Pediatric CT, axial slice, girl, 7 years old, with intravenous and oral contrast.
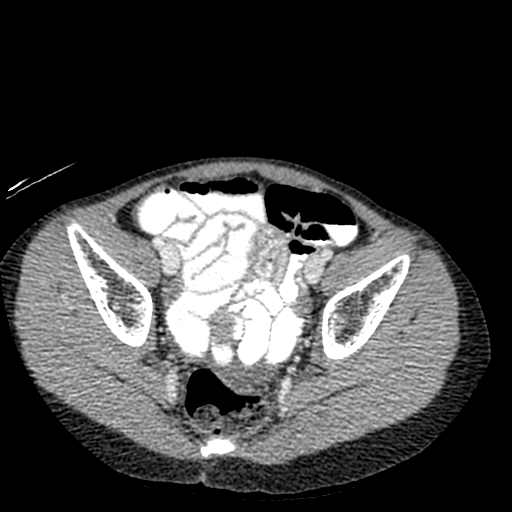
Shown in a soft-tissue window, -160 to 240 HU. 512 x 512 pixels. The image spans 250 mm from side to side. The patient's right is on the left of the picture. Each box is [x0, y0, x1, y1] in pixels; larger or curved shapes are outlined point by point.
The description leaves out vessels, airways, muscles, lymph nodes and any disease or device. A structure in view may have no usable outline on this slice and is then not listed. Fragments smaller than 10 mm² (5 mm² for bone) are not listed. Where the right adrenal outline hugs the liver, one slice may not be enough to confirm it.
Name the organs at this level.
Small intestine, large intestine, urinary bladder and rectum.
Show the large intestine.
Outline 236,177 266,180 335,195 349,206 357,224 314,221 291,224 279,231 268,219 265,199 261,193 189,193 177,187 179,183 186,181.
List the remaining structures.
- Small intestine: outline 161,187 190,196 259,195 266,223 280,233 313,225 356,227 355,240 351,244 327,253 313,265 309,310 299,327 293,350 284,359 268,364 243,364 238,359 242,351 243,316 232,303 216,306 205,320 209,359 187,353 176,341 167,324 166,313 182,292 182,256 173,243 142,232 133,221 137,204 152,190
- Urinary bladder: [208, 309, 239, 348]
- Rectum: outline 199,365 245,370 261,376 270,384 275,395 273,415 259,435 245,440 217,436 201,431 190,421 183,410 183,388 191,371
- Bones: outline 75,223 133,276 151,298 150,326 141,345 132,346 123,342 97,312 96,303 90,296 68,237 68,227; [201, 439, 234, 456]; outline 403,255 409,259 407,273 371,335 347,356 340,359 329,358 324,351 321,333 324,308 347,287
- Skin surface: outline 220,155 290,160 353,188 424,229 446,250 469,280 487,326 487,361 452,419 413,456 351,483 293,494 243,493 147,481 127,475 97,456 65,426 39,391 20,354 1,300 1,254 35,221 66,202 111,188 162,166